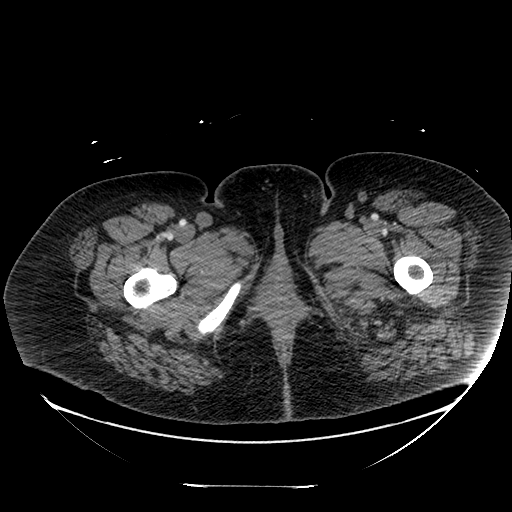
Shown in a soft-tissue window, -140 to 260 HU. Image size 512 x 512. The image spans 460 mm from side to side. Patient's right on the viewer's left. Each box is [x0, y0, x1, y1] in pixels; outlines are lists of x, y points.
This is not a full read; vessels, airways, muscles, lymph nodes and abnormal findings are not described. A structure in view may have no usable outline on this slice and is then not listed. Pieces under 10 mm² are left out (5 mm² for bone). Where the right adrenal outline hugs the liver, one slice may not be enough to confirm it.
Transverse CT slice, 15-year-old girl, contrast-enhanced.
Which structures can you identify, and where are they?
- Upper right femur: [123, 268, 176, 308]; area 12.0 cm²
- Upper left femur: [393, 256, 432, 293]; area 9.1 cm²
- Remaining bones: outline 235,284 239,284 240,288 224,318 213,330 203,333 198,328 200,321 205,318 223,300 231,287
- Body surface (skin): outline 359,152 399,152 457,168 491,195 510,220 510,293 492,355 468,388 441,391 393,407 337,419 193,425 149,417 119,407 24,362 9,323 3,299 4,287 29,240 51,212 72,193 101,180 164,170 191,174 210,188 236,170 262,164 293,164 319,175 339,158